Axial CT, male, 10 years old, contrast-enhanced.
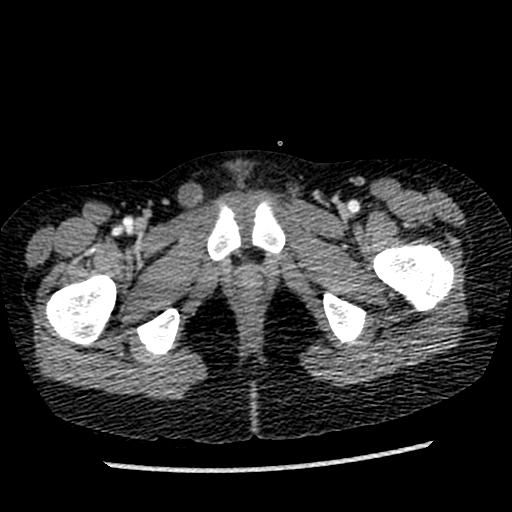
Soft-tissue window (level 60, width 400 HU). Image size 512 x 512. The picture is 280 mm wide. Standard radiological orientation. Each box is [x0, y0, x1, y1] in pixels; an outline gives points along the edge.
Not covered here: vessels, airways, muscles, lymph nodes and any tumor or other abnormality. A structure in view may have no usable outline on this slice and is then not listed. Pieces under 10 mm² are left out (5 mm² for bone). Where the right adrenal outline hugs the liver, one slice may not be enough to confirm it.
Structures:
The rectum is at [238, 292, 260, 312]; 1.1 cm². The prostate is at [232, 262, 264, 292]; 2.4 cm². Left proximal femur: outline 415,246 435,247 453,267 453,281 449,291 436,305 426,311 420,311 405,292 392,287 378,276 373,265 375,257 381,251 390,247; 10.8 cm². Other bones at outline 94,275 106,275 115,284 114,304 96,338 87,344 76,343 57,333 47,317 46,306 57,291 73,283 85,281; [137, 308, 179, 355]; [207, 206, 240, 260]; [252, 203, 285, 253]; [323, 293, 365, 342]. Skin surface: outline 230,150 271,150 318,162 420,158 447,164 476,182 509,220 511,239 510,299 491,355 479,377 461,393 406,419 291,442 249,440 224,446 169,440 138,442 86,431 61,419 38,390 22,359 1,298 1,224 26,200 51,188 150,179 193,158.